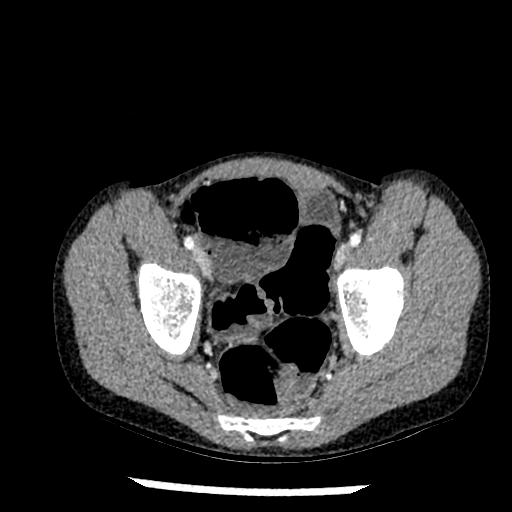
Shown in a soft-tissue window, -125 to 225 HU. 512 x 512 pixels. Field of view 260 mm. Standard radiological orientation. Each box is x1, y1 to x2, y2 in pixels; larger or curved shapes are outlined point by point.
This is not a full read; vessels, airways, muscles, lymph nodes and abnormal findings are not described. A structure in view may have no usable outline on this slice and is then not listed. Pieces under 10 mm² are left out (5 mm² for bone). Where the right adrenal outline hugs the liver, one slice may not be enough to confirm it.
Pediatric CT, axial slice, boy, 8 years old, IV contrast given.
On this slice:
[{"structure": "large intestine", "location": ["outline [252, 175, 274, 176, 291, 186, 299, 203, 298, 231, 305, 225, 318, 224, 333, 233, 331, 298, 321, 313, 279, 315, 254, 337, 215, 341, 208, 332, 212, 303, 218, 296, 231, 293, 248, 282, 223, 283, 214, 276, 203, 248, 194, 234, 180, 223, 178, 210, 182, 201, 202, 184]"]},
{"structure": "rectum", "location": ["outline [291, 316, 319, 318, 332, 331, 331, 347, 313, 390, 292, 413, 254, 417, 236, 412, 226, 402, 220, 385, 217, 369, 220, 352, 233, 343, 259, 340, 273, 326]"]},
{"structure": "urinary bladder", "location": ["outline [309, 189, 323, 190, 328, 192, 333, 197, 337, 207, 339, 220, 339, 226, 336, 230, 331, 229, 323, 222, 305, 222, 302, 220, 300, 194, 303, 191]"]},
{"structure": "bones", "location": ["outline [148, 263, 155, 263, 171, 272, 190, 274, 199, 283, 200, 302, 194, 330, 189, 345, 181, 354, 173, 354, 160, 347, 144, 323, 139, 297, 139, 273, 141, 267]", "outline [219, 416, 243, 418, 245, 420, 278, 418, 308, 420, 311, 418, 319, 417, 319, 421, 311, 430, 301, 428, 283, 429, 277, 433, 260, 434, 248, 429, 243, 432, 236, 429, 226, 430, 222, 427, 218, 419]", "outline [386, 266, 397, 270, 402, 278, 403, 305, 390, 339, 377, 351, 364, 355, 353, 348, 347, 335, 337, 281, 348, 269, 371, 270]"]},
{"structure": "skin surface", "location": ["outline [251, 151, 299, 156, 366, 179, 379, 178, 402, 169, 422, 169, 439, 177, 456, 194, 483, 243, 489, 269, 490, 313, 483, 368, 473, 389, 455, 411, 428, 425, 349, 453, 308, 458, 260, 458, 216, 453, 155, 435, 108, 417, 78, 397, 60, 362, 53, 318, 56, 259, 74, 218, 97, 192, 112, 184, 160, 182, 217, 158]"]}]